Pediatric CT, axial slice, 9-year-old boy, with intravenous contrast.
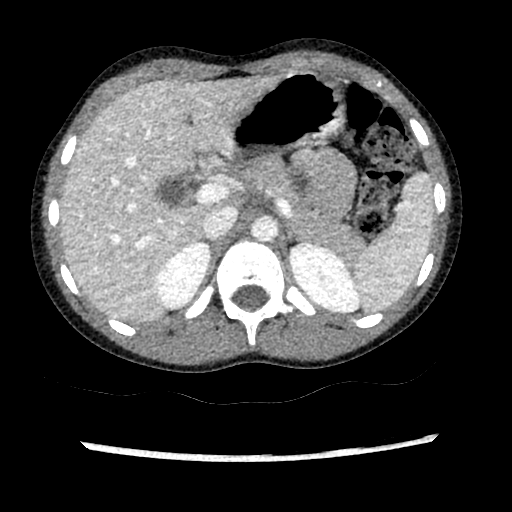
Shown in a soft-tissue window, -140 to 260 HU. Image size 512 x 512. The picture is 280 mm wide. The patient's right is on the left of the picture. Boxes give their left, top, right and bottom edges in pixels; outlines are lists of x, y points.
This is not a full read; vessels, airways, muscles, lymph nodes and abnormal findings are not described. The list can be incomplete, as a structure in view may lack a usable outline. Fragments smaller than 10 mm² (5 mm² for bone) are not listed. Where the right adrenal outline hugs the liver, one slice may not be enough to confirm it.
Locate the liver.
Outline (282, 73) (235, 120) (220, 147) (196, 155) (185, 172) (158, 179) (152, 189) (161, 204) (173, 209) (218, 203) (233, 190) (245, 193) (249, 201) (206, 213) (201, 219) (204, 238) (188, 242) (160, 264) (153, 277) (152, 292) (155, 301) (167, 312) (164, 316) (143, 322) (127, 322) (105, 315) (81, 291) (72, 275) (62, 245) (59, 221) (66, 174) (78, 144) (94, 118) (122, 94) (150, 82) (199, 82); area 84.2 cm².
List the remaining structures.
- Vertebral canal: outline (243, 284) (257, 284) (264, 288) (267, 294) (267, 300) (265, 304) (258, 310) (247, 311) (238, 307) (235, 304) (233, 300) (234, 291)
- Gallbladder: outline (172, 177) (183, 178) (190, 185) (192, 189) (192, 200) (189, 204) (183, 206) (170, 206) (164, 203) (157, 196) (155, 192) (156, 185) (160, 181); area 2.7 cm²
- Spleen: outline (418, 171) (429, 176) (433, 196) (433, 220) (424, 257) (409, 286) (396, 302) (366, 314) (354, 280) (356, 265) (366, 247) (391, 224) (406, 180); area 18.9 cm²
- Stomach: outline (299, 71) (324, 74) (336, 84) (341, 98) (337, 134) (324, 142) (246, 158) (228, 148) (226, 142) (239, 119) (276, 83); area 20.5 cm²
- Pancreas: outline (275, 154) (283, 156) (291, 188) (298, 201) (311, 215) (329, 224) (348, 225) (364, 240) (365, 246) (358, 255) (352, 272) (331, 248) (304, 239) (294, 231) (290, 223) (291, 208) (285, 199) (261, 191) (242, 176) (242, 170) (248, 163); area 11.3 cm²
- Duodenum: outline (222, 149) (227, 149) (231, 151) (243, 161) (242, 166) (235, 173) (223, 174) (215, 171) (210, 167) (209, 157) (213, 153); area 2.0 cm²
- Small bowel: outline (319, 146) (332, 146) (338, 149) (354, 164) (357, 171) (358, 179) (351, 210) (339, 222) (331, 222) (315, 216) (296, 194) (288, 174) (286, 164) (293, 152); area 12.4 cm²
- Large bowel: outline (342, 79) (356, 80) (381, 96) (401, 117) (418, 151) (417, 168) (406, 177) (393, 201) (388, 224) (371, 238) (362, 235) (353, 223) (360, 180) (368, 157) (349, 151) (339, 143) (344, 113) (340, 88); area 22.3 cm²
- Left adrenal: left=284, top=223, right=302, bottom=244
- Right kidney: outline (194, 242) (203, 242) (208, 246) (210, 253) (209, 264) (201, 283) (189, 302) (180, 308) (167, 310) (161, 306) (155, 296) (154, 281) (156, 275) (171, 256); area 7.8 cm²
- Left kidney: outline (304, 242) (323, 246) (341, 260) (359, 296) (360, 304) (356, 310) (347, 313) (329, 311) (313, 301) (301, 289) (290, 267) (289, 252) (293, 246); area 10.1 cm²
- Bone: left=48, top=200, right=59, bottom=225; left=61, top=136, right=76, bottom=164; left=61, top=264, right=78, bottom=293; left=109, top=319, right=135, bottom=336; outline (208, 286) (211, 286) (213, 290) (206, 306) (196, 316) (187, 318) (185, 315) (186, 312); outline (241, 242) (266, 246) (276, 256) (283, 274) (282, 301) (285, 305) (292, 307) (291, 311) (278, 311) (271, 317) (263, 318) (255, 329) (253, 344) (249, 342) (244, 323) (227, 315) (216, 279) (218, 268) (228, 250) with a hole (252, 283) (261, 285) (269, 293) (270, 299) (260, 309) (249, 312) (240, 309) (229, 297) (239, 286); outline (292, 286) (295, 287) (311, 304) (314, 309) (313, 314) (305, 314) (286, 297) (287, 291); left=354, top=313, right=382, bottom=328; left=410, top=119, right=428, bottom=145; left=417, top=254, right=433, bottom=285; left=433, top=183, right=445, bottom=212
- Body surface (skin): outline (301, 38) (336, 41) (378, 61) (425, 107) (447, 141) (459, 177) (461, 227) (451, 267) (432, 302) (409, 326) (388, 341) (358, 357) (326, 367) (244, 363) (214, 371) (183, 373) (123, 359) (89, 341) (63, 317) (44, 288) (34, 261) (30, 233) (32, 193) (38, 167) (76, 102) (102, 71) (141, 49) (179, 46) (217, 54) (242, 54)